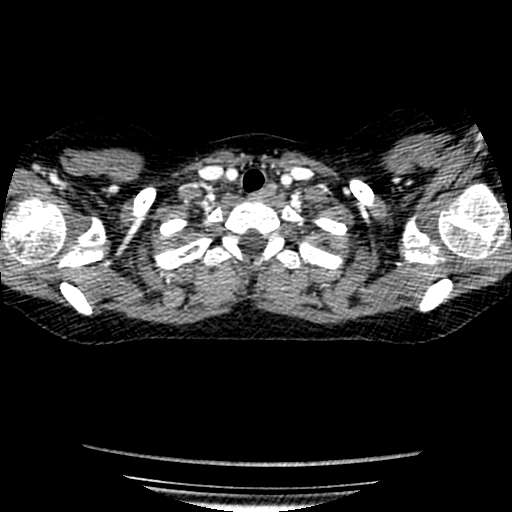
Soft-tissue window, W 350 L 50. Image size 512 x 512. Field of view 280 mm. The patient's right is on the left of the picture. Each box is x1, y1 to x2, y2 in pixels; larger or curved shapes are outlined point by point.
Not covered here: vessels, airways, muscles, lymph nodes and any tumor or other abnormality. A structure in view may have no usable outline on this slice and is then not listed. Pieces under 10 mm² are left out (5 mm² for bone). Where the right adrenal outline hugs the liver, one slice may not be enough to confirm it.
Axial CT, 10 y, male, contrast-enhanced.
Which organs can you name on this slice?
Spinal canal and esophagus.
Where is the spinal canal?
At x1=241 y1=233 x2=262 y2=256.
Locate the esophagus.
At x1=250 y1=182 x2=276 y2=198.
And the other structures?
- Bones: outline [28, 198, 41, 198, 53, 204, 59, 210, 65, 223, 65, 235, 57, 252, 46, 263, 31, 267, 14, 262, 3, 246, 4, 229, 10, 212, 18, 202]; x1=59 y1=248 x2=103 y2=267; outline [63, 282, 77, 288, 82, 293, 91, 308, 90, 313, 79, 311, 68, 301, 60, 288, 60, 285]; x1=78 y1=219 x2=105 y2=246; x1=133 y1=188 x2=155 y2=216; outline [201, 238, 206, 238, 210, 241, 205, 251, 199, 257, 181, 263, 177, 267, 171, 269, 167, 269, 158, 265, 156, 257, 161, 253, 171, 249, 177, 249]; x1=160 y1=218 x2=185 y2=236; x1=204 y1=248 x2=229 y2=264; x1=209 y1=208 x2=222 y2=221; x1=222 y1=236 x2=240 y2=257; x1=225 y1=202 x2=279 y2=234; x1=264 y1=234 x2=284 y2=258; x1=278 y1=250 x2=299 y2=267; x1=282 y1=209 x2=300 y2=221; outline [305, 242, 315, 248, 337, 256, 340, 260, 339, 263, 332, 269, 305, 260, 300, 253, 300, 248]; x1=317 y1=218 x2=346 y2=235; x1=350 y1=180 x2=373 y2=205; x1=403 y1=222 x2=429 y2=248; x1=405 y1=250 x2=437 y2=264; outline [443, 279, 448, 279, 452, 285, 447, 295, 433, 308, 422, 310, 420, 308, 420, 304, 428, 288]; outline [480, 184, 490, 192, 506, 217, 509, 229, 505, 241, 508, 243, 502, 256, 471, 260, 457, 250, 450, 249, 445, 243, 440, 233, 439, 218, 441, 213, 447, 212, 452, 202, 466, 190]
- Skin surface: outline [402, 108, 418, 110, 438, 122, 457, 118, 470, 120, 487, 147, 510, 210, 510, 292, 448, 335, 417, 344, 150, 339, 87, 345, 50, 333, 1, 296, 1, 211, 14, 172, 29, 144, 60, 128, 85, 120, 114, 119, 177, 140, 203, 141, 263, 133, 297, 140, 326, 141, 345, 136, 385, 112]